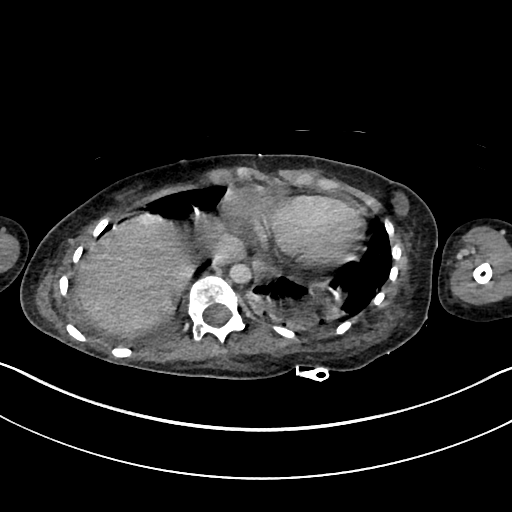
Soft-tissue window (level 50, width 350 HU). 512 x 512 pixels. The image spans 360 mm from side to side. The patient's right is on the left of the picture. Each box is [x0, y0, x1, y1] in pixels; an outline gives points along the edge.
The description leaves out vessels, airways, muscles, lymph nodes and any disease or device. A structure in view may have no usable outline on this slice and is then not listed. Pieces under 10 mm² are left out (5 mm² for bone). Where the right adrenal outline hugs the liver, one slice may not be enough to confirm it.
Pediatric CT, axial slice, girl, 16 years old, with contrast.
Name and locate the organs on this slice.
Liver at outline 198,213 213,217 210,254 190,275 172,318 159,327 134,334 110,333 96,326 76,299 78,273 90,249 114,227 134,216 154,215 175,223 186,223. Right breast at [113, 188, 140, 200]. The right lung is at outline 218,187 223,189 223,193 219,200 212,207 207,209 204,209 199,205 195,205 192,203 190,211 181,217 176,217 172,215 163,214 154,208 157,204 168,196 180,194 182,192 189,192 192,190 206,190 209,188. The spinal canal is at [203, 304, 231, 327]. The heart is at outline 235,184 288,188 345,201 356,208 364,220 363,244 345,263 324,272 307,271 271,253 249,256 219,267 212,254 214,225 222,197. The esophagus is at [254, 267, 277, 283]. Left lung: outline 375,223 380,224 387,235 391,258 389,272 386,279 379,286 375,287 369,302 356,313 352,314 344,308 350,290 338,281 337,277 350,265 359,264 363,260 368,251 370,240 376,230 374,227. Left breast: [391, 189, 409, 216]. The bones are at [59, 276, 67, 294]; [67, 325, 84, 341]; [73, 247, 81, 261]; [93, 220, 107, 235]; [112, 348, 130, 357]; outline 209,276 220,278 230,287 237,298 236,309 244,325 240,330 228,332 223,341 215,334 208,331 199,336 198,339 194,337 194,322 189,313 190,291 195,283 with a hole 212,300 224,303 233,314 229,321 220,328 209,326 202,319 201,313 207,305 206,303; [274, 326, 293, 337]; [337, 322, 350, 333]; [374, 293, 383, 304]; [386, 223, 393, 234]; [390, 267, 397, 280]; [392, 247, 400, 258]; [473, 263, 492, 283]. Skin surface: outline 220,154 315,156 365,168 413,191 431,212 439,240 432,257 433,284 429,310 419,330 392,351 350,371 341,371 332,365 302,365 261,379 181,377 117,365 74,349 43,333 28,320 20,293 14,285 0,288 1,216 16,222 31,241 37,242 66,215 122,178 179,160; outline 483,218 511,223 510,319 464,319 446,310 439,299 440,256 449,236 463,224.